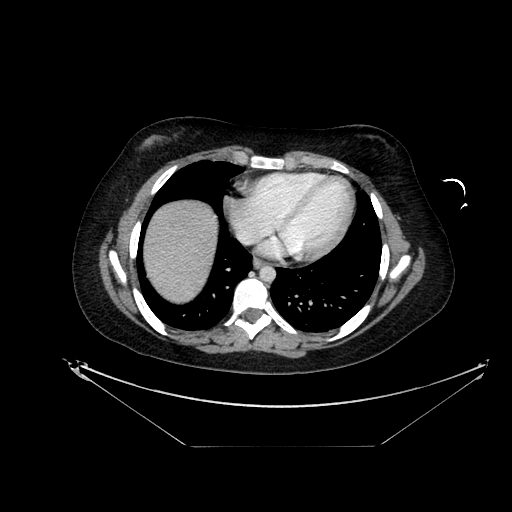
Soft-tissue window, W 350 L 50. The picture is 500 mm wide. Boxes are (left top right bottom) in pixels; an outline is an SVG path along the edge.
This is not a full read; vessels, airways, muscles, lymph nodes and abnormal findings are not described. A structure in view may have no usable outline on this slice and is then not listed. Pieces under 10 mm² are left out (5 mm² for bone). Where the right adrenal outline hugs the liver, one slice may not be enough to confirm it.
Pediatric CT, axial slice, girl aged 16, IV and oral contrast given.
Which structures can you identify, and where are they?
[{"structure": "spinal canal", "location": ["(244 307 260 321)"]},
{"structure": "right lung", "location": ["outline M223 225L225 232L251 256V268L247 274L224 286L231 292V303L226 313L205 329H183L164 322L144 298L138 277L139 267L143 269L145 278L163 300L175 306L190 304L202 293L210 278Z", "outline M203 160L228 162L242 169L228 180L221 198L220 214L216 212L210 203L195 197L172 199L162 203L153 212H149L155 195L173 174L190 164Z"]},
{"structure": "left lung", "location": ["outline M362 191L375 213L381 240L379 268L373 288L364 303L339 325L300 329L276 308L272 300V285L278 269L305 268L330 253L350 228L359 205L358 193Z with a hole M310 298L314 304L308 310L307 301Z with a hole M300 301L303 302L301 313L296 307Z"]},
{"structure": "heart", "location": ["outline M253 170H321L344 177L355 195V211L340 241L321 257L300 266L280 265L250 252L231 231L222 202L231 190V179Z"]},
{"structure": "esophagus", "location": ["(253 259 262 268)"]},
{"structure": "right breast", "location": ["outline M180 117L205 118L230 123L236 129L235 139L227 145L175 157L147 168H133L117 162L130 139L139 130L156 122Z"]},
{"structure": "left breast", "location": ["outline M349 125H369L393 136L410 157L413 169L410 182L398 189H383L357 167L335 157L309 151L304 145V136L308 130Z"]},
{"structure": "liver", "location": ["outline M179 200L205 202L215 213L218 222L215 252L205 283L191 300L182 303L169 301L157 292L148 278L143 258L145 235L153 214L162 205Z"]},
{"structure": "skeleton", "location": ["outline M111 252H114L117 256L119 265L125 274L124 281L121 280L111 262Z", "(129 222 140 257)", "outline M134 290H136L142 296L149 309L161 322L163 330L165 332L164 334L156 330L143 316L136 303L134 297Z", "outline M174 166L175 169L173 172L161 186L152 193V188L159 177L164 172Z", "outline M250 278H254L263 284L267 294L265 301L270 304L273 310L294 330V332L285 330L272 318L267 325L258 331L252 338H250L247 332L243 328L236 325L235 322L237 320H241L249 324H254L263 314H269L264 308L251 306H248L238 313L235 318L228 325H226L235 312L234 296L236 289L241 282Z", "(251 157 283 168)", "outline M366 306L369 307L368 312L362 322L357 327L341 337L331 339L341 331L342 326L347 321Z", "(332 162 347 172)", "outline M372 194L376 197L381 206V217L377 215L372 204Z", "(380 245 389 278)", "outline M403 256H408L409 260L407 265L395 277H392L390 275L391 272L397 266Z"]},
{"structure": "outer skin contour", "location": ["outline M178 116H201L233 124L272 128H333L366 124L391 134L407 150L419 184L447 236L455 277L443 308L398 343L370 359L338 369L291 375H252L179 365L142 355L99 333L82 312L72 281V253L84 209L106 171L136 132L154 122Z"]}]